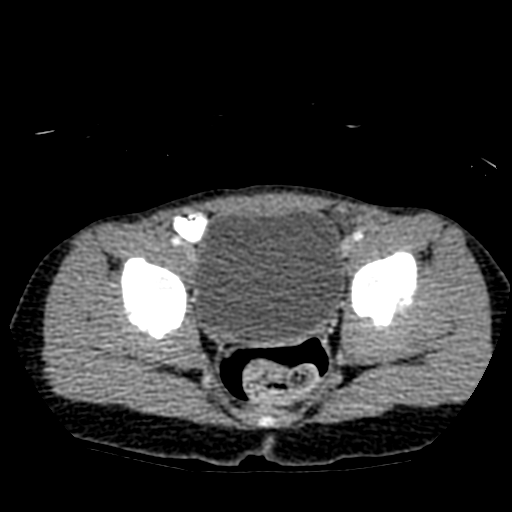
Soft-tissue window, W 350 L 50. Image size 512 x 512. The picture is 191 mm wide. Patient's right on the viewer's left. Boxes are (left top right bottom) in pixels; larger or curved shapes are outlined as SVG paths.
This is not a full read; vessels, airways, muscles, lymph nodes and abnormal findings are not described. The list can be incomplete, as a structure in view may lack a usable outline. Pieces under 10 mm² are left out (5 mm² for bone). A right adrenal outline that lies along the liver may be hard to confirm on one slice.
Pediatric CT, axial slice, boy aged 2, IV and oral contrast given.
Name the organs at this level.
Large intestine, urinary bladder and rectum.
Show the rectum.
Outline M310 334H321L326 339L331 352L332 371L313 393L290 410L270 415L246 409L230 399L218 383L213 370V355L219 341L235 338L282 343Z.
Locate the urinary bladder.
Outline M303 210H312L329 220L341 246L343 288L329 318L302 335L281 341L249 339L204 324L198 312L195 274L206 224L212 218L227 213L278 217Z.
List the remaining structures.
Large intestine: outline M186 210H196L207 217L201 235L197 241H189L181 236L175 230L172 224L175 216L178 213Z
Bones: outline M130 258H143L149 264L166 269L177 276L184 287L186 305L183 318L178 327L160 338L140 329L128 317L129 313L124 306L121 279L124 266Z; outline M396 252H406L412 256L416 267L415 288L410 297L411 302L401 308L398 307L386 326H377L371 317L360 316L354 310L351 295L352 282L362 267Z
Skin surface: outline M271 183L316 187L376 203L437 212L471 233L510 276L506 302L510 301V306L489 359L456 414L434 438L408 453L315 467H289L262 461L217 466L162 459L99 445L71 431L39 391L14 336L16 306L41 260L68 236L102 218L206 190Z